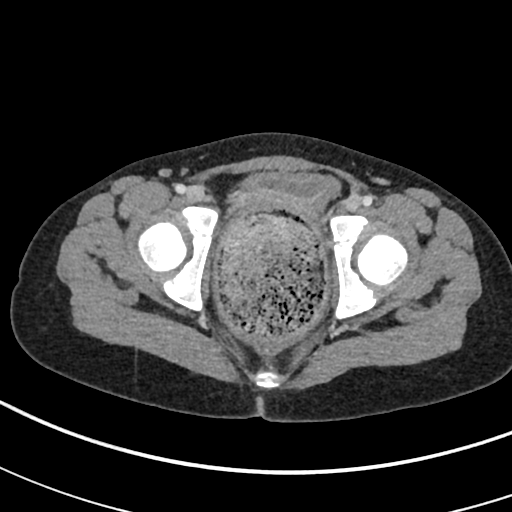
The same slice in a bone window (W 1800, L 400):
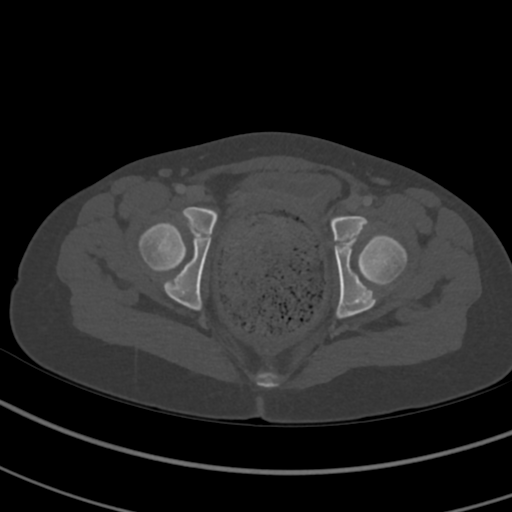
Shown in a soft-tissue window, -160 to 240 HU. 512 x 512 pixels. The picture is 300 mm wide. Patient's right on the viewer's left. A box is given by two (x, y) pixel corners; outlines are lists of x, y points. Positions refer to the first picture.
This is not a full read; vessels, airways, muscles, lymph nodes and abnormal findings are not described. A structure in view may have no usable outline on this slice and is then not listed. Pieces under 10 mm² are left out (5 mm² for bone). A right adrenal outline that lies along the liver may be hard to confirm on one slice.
Transverse CT slice, female aged 10, contrast given.
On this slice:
| Label | Position |
|---|---|
| Right proximal femur | (139, 223)-(186, 271) |
| Rectum | outline (259, 201) (282, 203) (310, 218) (325, 242) (330, 269) (329, 298) (322, 319) (300, 340) (271, 353) (252, 349) (226, 328) (216, 312) (211, 290) (214, 255) (226, 222) (241, 207) |
| Urinary bladder | (241, 171)-(341, 206) |
| Left proximal femur | (358, 234)-(407, 284) |
| Other bones | outline (190, 206) (208, 208) (217, 214) (200, 281) (200, 309) (192, 309) (179, 303) (171, 298) (164, 289) (164, 283) (172, 280) (193, 257) (194, 236) (188, 226) (187, 219) (182, 213) (185, 208); (258, 373)-(276, 387); outline (337, 216) (362, 216) (367, 221) (351, 246) (349, 266) (360, 281) (372, 291) (372, 296) (375, 299) (375, 303) (370, 308) (340, 318) (336, 315) (340, 295) (338, 270) (334, 253) (334, 246) (337, 242) (334, 240) (330, 225) (331, 220) |
| Skin surface | outline (258, 132) (284, 132) (319, 138) (398, 164) (443, 187) (475, 211) (510, 254) (510, 374) (467, 395) (424, 407) (346, 421) (274, 423) (261, 419) (197, 419) (137, 405) (58, 375) (25, 353) (12, 330) (12, 291) (29, 243) (57, 207) (116, 170) (143, 158) |